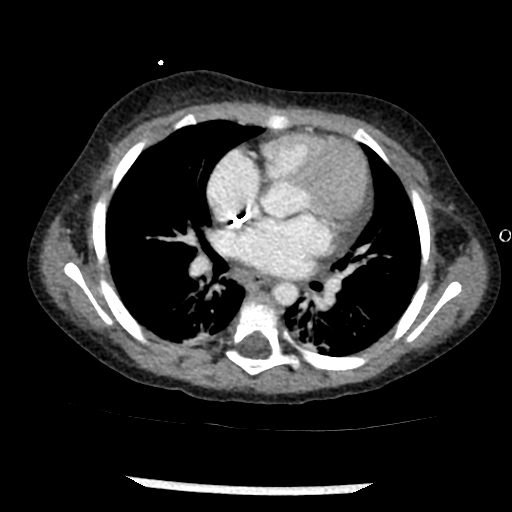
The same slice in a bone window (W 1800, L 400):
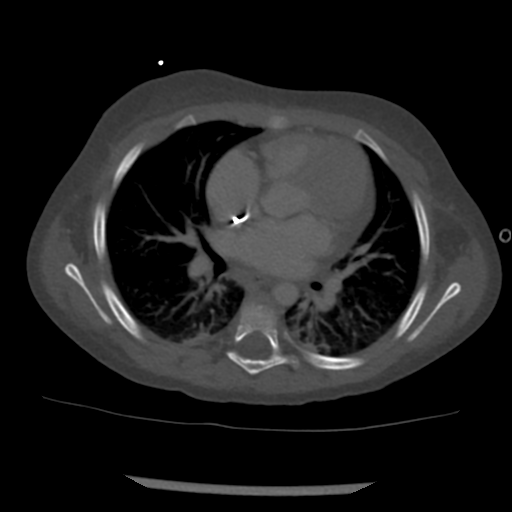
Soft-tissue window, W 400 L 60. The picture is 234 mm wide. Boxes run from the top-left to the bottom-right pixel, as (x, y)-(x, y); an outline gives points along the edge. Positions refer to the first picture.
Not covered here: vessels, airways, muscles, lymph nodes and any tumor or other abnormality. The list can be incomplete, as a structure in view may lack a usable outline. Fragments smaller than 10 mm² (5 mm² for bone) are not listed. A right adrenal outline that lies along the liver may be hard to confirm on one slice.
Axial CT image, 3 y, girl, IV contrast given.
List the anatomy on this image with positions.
[{"structure": "right lung", "location": ["outline (215, 120) (259, 131) (230, 147) (213, 164) (205, 180) (208, 222) (197, 225) (184, 215) (184, 232) (170, 225) (172, 235) (142, 234) (142, 243) (146, 240) (181, 242) (195, 250) (186, 264) (187, 277) (195, 287) (184, 294) (164, 319) (169, 319) (191, 298) (193, 300) (185, 315) (203, 310) (207, 318) (205, 321) (192, 320) (185, 328) (190, 331) (187, 333) (182, 331) (164, 337) (143, 323) (126, 304) (112, 272) (106, 221) (120, 183) (142, 154) (183, 128) with a hole (206, 154) (208, 157) (196, 191) (195, 176)", "outline (232, 284) (234, 286) (238, 286) (243, 291) (243, 296) (235, 312) (228, 318) (226, 317) (225, 311) (219, 315) (216, 312) (214, 306) (221, 309) (224, 308) (221, 304) (221, 301) (229, 290) (230, 285)"], "area": "area 34.1 cm²"},
{"structure": "left lung", "location": ["outline (369, 151) (375, 153) (397, 177) (409, 201) (419, 239) (417, 278) (405, 308) (383, 332) (376, 331) (372, 341) (358, 348) (356, 341) (360, 334) (352, 327) (350, 348) (334, 354) (332, 349) (337, 346) (327, 341) (321, 325) (342, 338) (325, 319) (327, 314) (337, 307) (339, 314) (335, 320) (346, 333) (356, 323) (353, 311) (342, 306) (343, 282) (371, 260) (393, 257) (390, 253) (371, 249) (377, 237) (386, 230) (383, 224) (368, 241) (358, 242) (376, 209) (376, 187) with a hole (356, 303) (380, 325) (362, 317) (354, 307)"], "area": "area 18.0 cm²"},
{"structure": "heart", "location": ["outline (282, 129) (316, 130) (352, 140) (366, 158) (373, 187) (372, 212) (364, 227) (324, 270) (304, 280) (283, 279) (243, 265) (214, 249) (206, 237) (214, 225) (207, 200) (207, 185) (217, 163) (239, 144)"], "area": "area 42.0 cm²"},
{"structure": "esophagus", "location": ["(246, 274)-(274, 291)"]},
{"structure": "bone", "location": ["outline (70, 262) (74, 264) (80, 271) (83, 280) (95, 301) (111, 320) (110, 324) (106, 323) (102, 319) (84, 290) (64, 271) (64, 267) (66, 264)", "(92, 202)-(105, 261)", "outline (102, 281) (104, 281) (112, 289) (127, 312) (135, 321) (139, 327) (139, 330) (144, 340) (143, 341) (132, 335) (116, 319) (101, 291)", "outline (141, 142) (143, 143) (141, 150) (116, 185) (113, 187) (113, 176) (118, 164) (131, 148)", "(176, 114)-(195, 127)", "outline (252, 303) (256, 306) (264, 306) (268, 311) (271, 310) (273, 312) (279, 352) (282, 356) (289, 358) (293, 357) (297, 360) (295, 366) (290, 362) (282, 363) (255, 374) (250, 374) (228, 357) (226, 353) (234, 351) (243, 358) (266, 360) (273, 352) (269, 340) (259, 329) (255, 329) (238, 342) (234, 340) (242, 311) (245, 306) (249, 306)", "(269, 116)-(286, 127)", "outline (302, 350) (331, 357) (356, 357) (361, 358) (364, 361) (362, 364) (350, 369) (329, 370) (319, 368) (313, 365) (306, 359)", "outline (359, 129) (366, 133) (380, 147) (387, 160) (385, 160) (369, 145) (354, 137) (354, 135)", "outline (424, 283) (426, 283) (427, 289) (423, 303) (417, 315) (405, 332) (399, 337) (395, 338) (400, 320) (412, 302) (414, 296)", "outline (455, 281) (461, 286) (461, 290) (439, 308) (416, 337) (411, 341) (408, 341) (408, 336) (429, 315) (443, 295) (446, 288) (452, 282)", "outline (413, 192) (415, 192) (421, 200) (428, 221) (430, 243) (428, 257) (425, 262) (420, 242) (418, 223) (414, 210) (412, 196)"]},
{"structure": "body surface (skin)", "location": ["outline (193, 70) (220, 72) (290, 90) (364, 94) (390, 102) (413, 116) (438, 145) (481, 213) (495, 242) (500, 266) (499, 290) (491, 310) (480, 325) (439, 357) (387, 385) (353, 395) (298, 404) (211, 401) (154, 387) (118, 373) (74, 341) (47, 314) (30, 284) (28, 252) (37, 223) (55, 189) (114, 103) (146, 82)"]}]